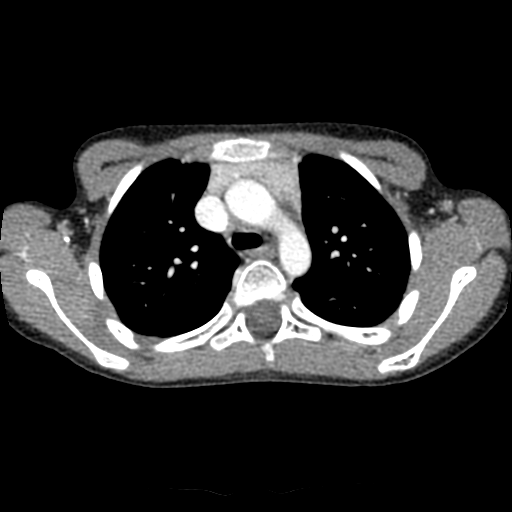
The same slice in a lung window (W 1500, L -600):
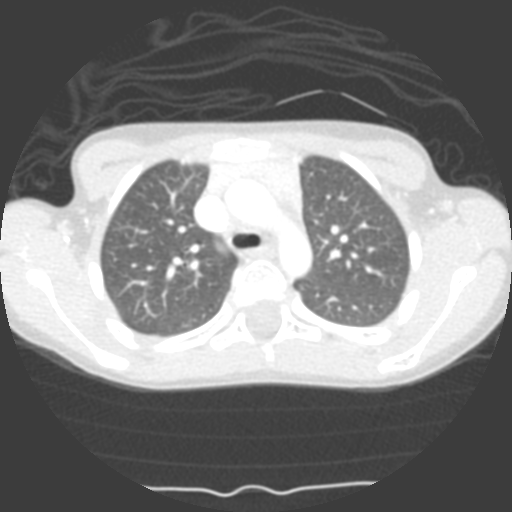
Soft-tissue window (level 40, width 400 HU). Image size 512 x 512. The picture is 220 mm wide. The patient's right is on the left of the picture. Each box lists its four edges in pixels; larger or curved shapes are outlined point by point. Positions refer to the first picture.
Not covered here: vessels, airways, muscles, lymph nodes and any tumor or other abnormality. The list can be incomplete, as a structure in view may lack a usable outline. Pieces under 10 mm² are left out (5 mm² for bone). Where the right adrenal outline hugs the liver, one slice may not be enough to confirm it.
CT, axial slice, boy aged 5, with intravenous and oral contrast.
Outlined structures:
- Spinal canal: left=248, top=303, right=280, bottom=334
- Right lung: outline (167, 160) (205, 167) (207, 177) (193, 206) (193, 218) (199, 227) (213, 234) (219, 240) (219, 248) (231, 252) (237, 262) (229, 288) (213, 316) (186, 331) (159, 335) (137, 331) (122, 319) (106, 290) (101, 248) (110, 220) (128, 190) (147, 169)
- Left lung: outline (310, 156) (340, 162) (356, 172) (391, 209) (405, 234) (408, 272) (403, 290) (392, 311) (375, 323) (352, 325) (327, 319) (311, 310) (295, 287) (296, 281) (310, 271) (313, 262) (312, 245) (303, 218) (300, 175) (301, 165)
- Thymus: outline (270, 160) (289, 160) (295, 164) (299, 185) (300, 209) (298, 212) (288, 203) (280, 201) (273, 196) (267, 186) (258, 179) (244, 176) (238, 177) (232, 180) (219, 194) (213, 193) (208, 189) (214, 164) (251, 163)
- Esophagus: left=255, top=245, right=274, bottom=256
- Bones: outline (31, 269) (42, 271) (49, 278) (53, 294) (59, 308) (75, 328) (96, 347) (125, 359) (128, 362) (125, 368) (119, 369) (105, 366) (96, 359) (92, 351) (85, 343) (61, 319) (45, 292) (27, 280) (26, 273); left=88, top=262, right=102, bottom=298; left=106, top=319, right=137, bottom=348; outline (137, 166) (141, 167) (139, 172) (121, 195) (111, 211) (109, 211) (108, 209) (110, 200) (118, 185) (124, 176) (130, 170); outline (225, 303) (227, 303) (231, 309) (230, 317) (203, 343) (183, 350) (172, 352) (159, 351) (155, 348) (155, 346) (165, 340) (190, 332) (203, 326) (220, 312); outline (240, 313) (244, 316) (245, 327) (253, 340) (251, 342) (246, 340) (238, 340) (232, 342) (219, 350) (214, 348) (210, 344) (211, 340) (227, 330) (233, 324) (236, 317); left=212, top=138, right=269, bottom=161; left=234, top=260, right=285, bottom=305; left=264, top=344, right=273, bottom=360; outline (284, 305) (287, 307) (292, 317) (298, 322) (306, 326) (318, 328) (320, 332) (319, 339) (313, 340) (304, 339) (300, 337) (290, 337) (278, 342) (274, 342) (273, 340) (282, 324) (281, 310) (282, 306); outline (296, 297) (299, 299) (303, 306) (314, 315) (332, 324) (355, 328) (385, 328) (389, 331) (390, 334) (385, 341) (378, 344) (363, 344) (351, 340) (336, 331) (325, 329) (316, 323) (308, 321) (298, 315) (292, 308) (292, 302); outline (343, 153) (361, 162) (373, 175) (379, 185) (379, 188) (373, 185) (348, 163) (341, 156) (341, 154); outline (464, 266) (473, 267) (476, 271) (476, 274) (462, 288) (448, 314) (423, 347) (415, 364) (403, 369) (398, 368) (381, 372) (378, 369) (378, 366) (385, 359) (402, 354) (411, 349) (424, 337) (437, 321) (448, 301) (452, 276) (458, 269); left=398, top=290, right=418, bottom=323; left=409, top=233, right=421, bottom=269
- Skin surface: outline (270, 122) (347, 122) (394, 130) (422, 149) (443, 180) (481, 192) (496, 201) (510, 215) (511, 271) (510, 302) (494, 326) (478, 342) (440, 368) (396, 384) (352, 387) (256, 382) (181, 388) (145, 387) (98, 375) (31, 341) (14, 327) (1, 304) (1, 213) (24, 201) (64, 202) (72, 192) (76, 155) (86, 141) (107, 130) (140, 124)